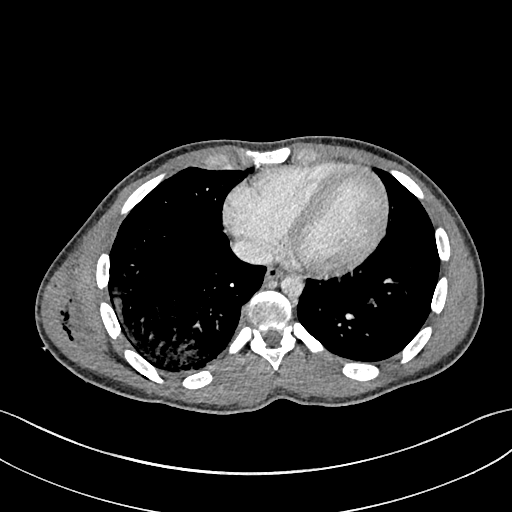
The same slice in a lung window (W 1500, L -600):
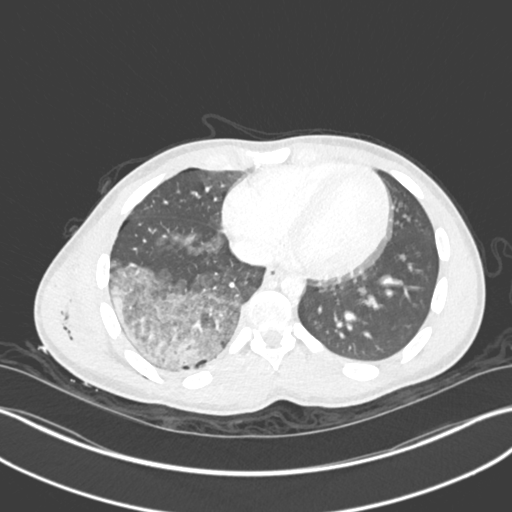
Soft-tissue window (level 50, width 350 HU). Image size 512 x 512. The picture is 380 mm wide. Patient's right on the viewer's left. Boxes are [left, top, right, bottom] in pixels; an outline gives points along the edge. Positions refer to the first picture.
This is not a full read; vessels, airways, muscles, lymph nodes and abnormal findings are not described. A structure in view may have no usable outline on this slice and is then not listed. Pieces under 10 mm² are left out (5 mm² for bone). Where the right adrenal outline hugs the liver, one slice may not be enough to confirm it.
Axial CT image, 15 y, boy, with contrast.
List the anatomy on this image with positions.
Vertebral canal: outline 270,330 276,331 279,334 280,338 276,344 268,344 264,340 264,335
Right lung: outline 187,168 216,172 238,170 242,173 221,205 221,231 229,242 229,249 239,260 265,268 261,284 239,307 237,324 223,346 216,340 216,335 210,335 210,331 202,326 198,311 193,321 189,314 176,312 176,307 185,299 181,295 172,294 166,300 170,304 167,309 154,304 154,316 146,314 128,322 124,313 126,287 110,283 110,252 126,217 159,184 with a hole 143,274 148,279 147,283 134,279 with a hole 218,311 224,314 219,319 220,332 215,329 214,321
Left lung: outline 379,170 390,174 424,209 433,227 439,271 429,312 417,332 392,355 364,361 344,357 328,349 300,322 298,303 308,280 316,280 320,286 329,280 339,283 345,276 352,278 355,273 360,274 386,237 392,220 390,211 394,207 377,173 with a hole 385,277 390,277 398,283 383,284 382,280 with a hole 370,297 376,301 376,308 366,303 with a hole 347,311 355,316 354,320 345,319
Heart: outline 306,164 363,167 378,178 385,191 387,215 379,242 359,264 341,275 317,277 279,263 245,261 233,251 226,236 223,208 227,196 236,186 267,168
Esophagus: outline 270,267 276,267 281,269 284,272 283,277 280,279 271,279 264,282 266,273
Bone: outline 103,254 105,254 109,260 109,276 107,283 103,287 100,287 96,281 96,267 98,260; outline 103,303 107,304 112,309 119,324 119,333 115,337 112,337 109,334 102,320 100,314 100,306; outline 160,175 162,177 154,187 127,211 122,211 122,208 127,199 141,185; outline 127,350 135,352 150,364 154,368 161,381 154,381 133,367 126,359 125,352; outline 202,371 207,371 211,376 211,380 207,384 202,387 194,389 191,389 184,385 183,382 187,377; outline 270,322 283,322 286,326 293,326 296,323 300,324 321,345 321,349 313,351 301,339 296,337 292,348 282,356 277,368 274,368 263,356 255,352 248,340 235,352 233,353 230,351 232,343 244,328 249,328 252,331 258,330 263,324 with a hole 270,325 283,331 281,345 278,348 268,349 259,333 261,329 266,329; outline 282,148 286,148 289,152 284,160 278,163 256,163 254,158 248,154 248,152 271,152; outline 265,291 277,292 281,294 289,302 290,311 288,316 284,310 275,302 268,303 265,301 261,301 254,304 251,303 252,299 257,294; outline 351,363 368,364 374,366 377,369 377,374 371,379 353,379 343,372 344,367 347,364; outline 394,171 401,172 408,176 419,187 422,196 419,197 415,195 401,183 393,175 392,173; outline 425,328 429,328 431,330 429,338 425,344 408,361 402,361 403,351 406,346; outline 443,278 447,282 445,302 441,310 439,312 436,312 432,308 432,299 439,281; outline 440,228 447,235 449,242 449,256 446,259 441,258 436,244 436,231
Body surface (skin): outline 302,136 351,138 389,150 424,173 458,213 481,265 483,308 472,340 451,365 430,377 359,403 328,406 279,399 251,411 220,414 141,401 114,393 85,381 47,350 35,317 36,298 42,280 58,254 119,182 156,156 185,144 207,140 273,142